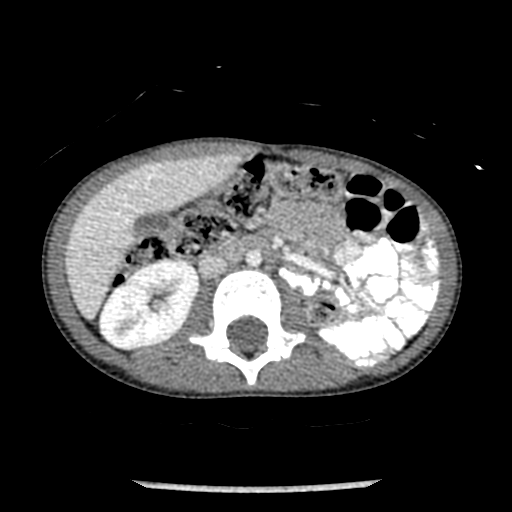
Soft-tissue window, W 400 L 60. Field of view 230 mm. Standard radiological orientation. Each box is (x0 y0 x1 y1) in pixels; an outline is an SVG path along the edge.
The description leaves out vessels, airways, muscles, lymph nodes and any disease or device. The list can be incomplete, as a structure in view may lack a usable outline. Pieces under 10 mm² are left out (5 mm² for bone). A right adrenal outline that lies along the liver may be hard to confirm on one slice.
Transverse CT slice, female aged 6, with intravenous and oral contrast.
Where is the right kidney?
Outline M173 261L189 265L198 277V286L187 315L177 331L161 341L142 347L122 348L105 340L99 322L110 297L133 274L148 266Z.
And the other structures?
- Liver: outline M233 153L243 157L239 165L208 190L171 207L153 209L135 218L131 243L96 313L91 319L85 318L72 298L66 254L74 222L89 201L116 178L142 166Z
- Gallbladder: (135 215 167 232)
- Small intestine: outline M353 174L379 180L414 203L435 232L439 255V297L421 331L394 355L370 362H361L323 339V329L338 316L337 304L328 293L302 294L288 288L279 280L272 263L260 249L232 259L225 258L221 252L226 242L252 232L264 213L278 202L342 203L347 179Z
- Large intestine: outline M260 154L280 156L303 166L335 170L343 181L344 201L339 204L274 202L253 229L230 237L198 255L155 263L114 283L119 265L137 239L167 231L171 210L206 193L246 160Z; (304 294 337 327)
- Bones: outline M236 271L264 274L279 294L282 329L290 334L302 333L305 336L303 341L294 345L289 357L271 360L262 366L252 384L248 383L237 366L227 361L209 359L204 347L189 339L208 336L213 331L214 294L221 280Z with a hole M245 314L258 317L268 328L267 351L252 361H246L232 353L228 349L226 338L227 325Z
- Skin surface: outline M200 136L234 137L261 143H298L341 150L395 172L430 196L453 229L462 268L453 317L431 352L412 369L387 383L362 391L319 397H171L122 383L86 361L57 327L43 289L42 249L56 209L81 179L103 164L148 146Z